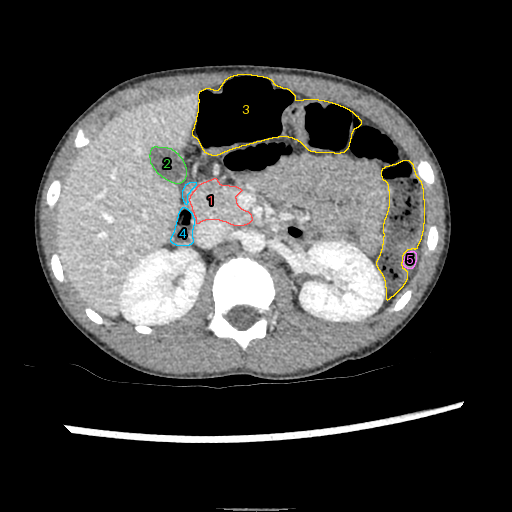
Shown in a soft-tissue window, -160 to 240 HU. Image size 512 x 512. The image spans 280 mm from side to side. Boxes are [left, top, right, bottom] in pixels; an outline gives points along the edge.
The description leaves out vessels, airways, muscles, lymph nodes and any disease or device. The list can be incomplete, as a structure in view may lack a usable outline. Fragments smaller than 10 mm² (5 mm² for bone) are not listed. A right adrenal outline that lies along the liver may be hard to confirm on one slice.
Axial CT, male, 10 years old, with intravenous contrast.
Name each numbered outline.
1: pancreas
2: gallbladder
3: large intestine
4: duodenum
5: spleen
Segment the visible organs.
Liver at outline 188,93 195,94 196,108 186,142 178,147 152,145 147,152 151,169 179,191 180,202 173,227 166,241 148,252 125,274 119,287 119,314 108,316 79,295 62,263 56,235 56,212 62,188 78,154 112,118 142,104. Right kidney at outline 162,248 169,252 191,248 201,257 205,272 197,298 193,306 174,321 155,325 135,324 120,310 124,280 141,261. Gallbladder at outline 154,146 171,148 178,153 182,158 186,167 186,176 182,182 171,182 156,172 150,163 149,157 150,150. Duodenum at outline 182,207 187,208 192,213 194,218 194,225 192,230 193,242 189,245 176,245 170,241 170,238 175,228 178,213; [182, 182, 196, 204]. Pancreas at outline 213,178 216,178 222,185 236,186 242,190 235,197 236,202 242,209 251,214 252,220 249,223 244,225 233,225 218,219 206,219 196,223 196,218 189,201 190,195 199,184. The large intestine is at outline 237,74 267,77 276,85 289,89 296,100 318,99 343,106 358,116 361,124 353,130 348,148 340,153 310,151 296,139 279,136 217,155 208,154 192,135 198,111 198,93 205,88 217,90 225,79; outline 402,160 409,160 413,164 415,173 421,181 424,223 417,248 408,249 402,256 401,264 407,271 407,279 387,300 385,281 376,265 382,248 383,223 389,206 388,185 382,179 381,170. Small intestine: outline 365,124 385,132 400,151 399,160 379,170 379,177 387,187 387,206 381,221 381,244 373,259 354,243 341,239 319,240 304,249 292,249 277,238 280,224 305,225 310,219 310,212 285,212 268,203 260,203 258,195 236,184 222,164 222,157 228,152 277,138 294,140 313,154 344,154 351,146 354,132. The spinal canal is at outline 239,305 251,306 255,310 257,315 254,323 243,330 236,329 230,324 227,319 229,311 233,307. Left kidney at outline 325,241 347,242 355,246 378,272 384,286 384,297 381,306 370,316 351,322 326,320 312,315 300,304 298,296 307,281 319,281 332,289 339,288 343,283 328,267 318,265 308,257 311,246. Spleen: [403, 251, 416, 268]. Bones: [46, 181, 60, 206]; [51, 254, 64, 281]; [75, 130, 89, 147]; [85, 308, 102, 323]; [135, 325, 151, 333]; outline 239,257 249,258 263,267 272,279 275,292 267,309 260,311 260,308 249,304 236,304 221,315 239,331 247,330 261,319 266,321 265,335 262,338 250,340 244,348 233,338 218,337 209,326 215,313 212,291 214,282 223,265; [393, 291, 411, 310]; [418, 161, 434, 184]; [427, 227, 438, 250]. Skin surface: outline 200,66 298,68 353,80 376,90 398,106 427,142 439,164 447,190 450,216 447,254 437,281 423,304 389,341 374,352 299,379 246,376 168,379 140,372 113,358 80,331 60,307 40,263 34,225 38,189 54,149 71,124 118,84 153,72.